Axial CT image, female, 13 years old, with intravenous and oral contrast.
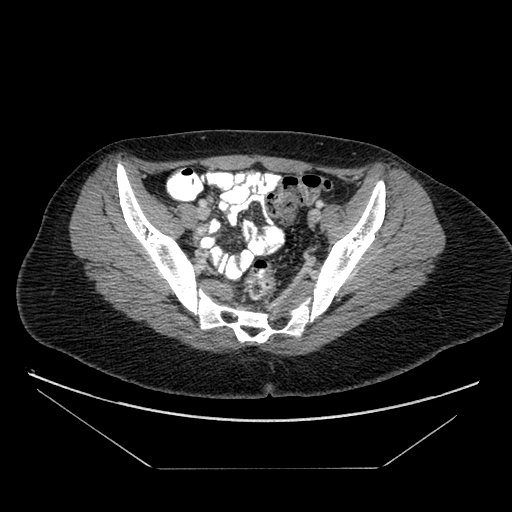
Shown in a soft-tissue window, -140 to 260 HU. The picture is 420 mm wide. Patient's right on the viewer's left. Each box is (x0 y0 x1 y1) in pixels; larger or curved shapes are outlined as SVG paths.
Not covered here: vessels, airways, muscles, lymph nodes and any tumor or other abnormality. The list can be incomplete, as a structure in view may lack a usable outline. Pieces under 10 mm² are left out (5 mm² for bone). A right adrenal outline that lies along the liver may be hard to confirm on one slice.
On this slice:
Small intestine: outline M209 170H260L280 176L274 188L264 195L263 203L269 218L283 230L285 241L270 255H256L236 279L226 277L207 258L198 243V226L211 218L217 219L220 226L214 238L215 243L226 252L238 254L247 247L242 220H251L260 228L266 223V219L260 203L253 200L247 209L238 212L236 223L232 225L218 207L221 190L205 183L202 178V173Z
Large intestine: outline M179 167H191L201 180L204 188L197 196L196 201H177L172 199L168 195L165 186L166 180L169 174Z; outline M258 257L265 258L270 262L273 270L276 287L275 293L262 302L252 301L248 297L245 288L246 274L255 259Z; outline M294 173L319 174L331 180L333 188L330 191L322 190L311 204L300 207L296 212L293 223L285 227L274 221L268 214L265 195L277 187L284 175Z
Bones: outline M119 165L123 167L146 219L177 244L194 268L195 288L220 306L264 314L268 325L277 330V333L274 332L263 342L241 341L228 325L201 327L200 316L179 300L146 249L128 227L118 193Z with a hole M223 309L233 312L238 319L226 324L219 315Z with a hole M242 325H253L263 330L250 337L240 328Z; outline M380 181L385 187V212L372 242L321 313L312 320H308L298 335L280 331L286 327L295 309L305 302L309 310L312 308L318 276L332 247L359 221L376 184Z
Skin surface: outline M218 129L285 130L366 142L392 152L461 193L478 206L511 242L510 291L500 324L489 333L445 349L424 363L378 383L312 397L243 400L187 397L146 389L98 371L35 340L24 327L18 312L16 281L46 206L64 179L88 156L113 142Z